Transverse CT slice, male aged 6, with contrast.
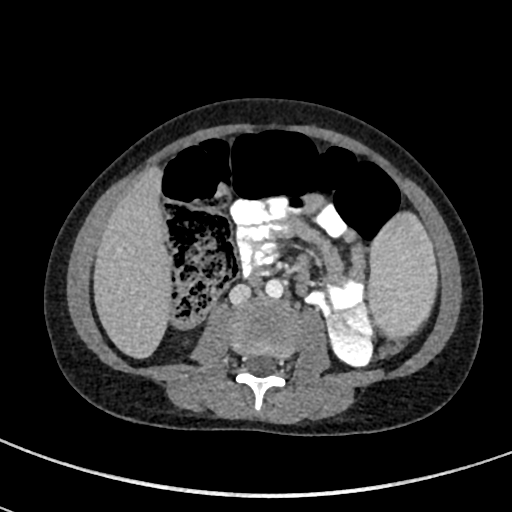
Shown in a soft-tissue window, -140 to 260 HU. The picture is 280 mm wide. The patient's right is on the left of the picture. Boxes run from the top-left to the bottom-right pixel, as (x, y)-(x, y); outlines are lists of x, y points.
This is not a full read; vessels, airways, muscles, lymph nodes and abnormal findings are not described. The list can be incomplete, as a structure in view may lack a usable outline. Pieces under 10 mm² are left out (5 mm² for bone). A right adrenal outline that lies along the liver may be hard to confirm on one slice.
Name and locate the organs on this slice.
[{"structure": "liver", "location": ["outline (153, 167) (158, 168) (156, 199) (165, 268) (166, 326) (154, 351) (148, 357) (135, 358) (115, 344) (102, 324) (94, 298) (94, 272) (111, 210) (136, 178)"]},
{"structure": "large intestine", "location": ["outline (265, 130) (295, 131) (311, 140) (318, 154) (315, 186) (305, 194) (276, 194) (254, 199) (239, 196) (231, 187) (231, 202) (220, 211) (230, 218) (233, 226) (239, 277) (215, 301) (200, 324) (186, 331) (180, 330) (169, 323) (167, 315) (167, 268) (157, 195) (162, 165) (177, 151) (205, 138) (225, 138) (231, 147) (238, 136)", "outline (363, 160) (381, 167) (395, 182) (401, 194) (401, 203) (397, 211) (370, 240) (349, 226) (332, 204) (334, 192)", "outline (405, 337) (409, 340) (409, 342) (398, 353) (387, 359) (381, 359) (378, 356) (377, 348) (384, 339) (395, 339)"]},
{"structure": "small intestine", "location": ["outline (332, 144) (343, 146) (358, 157) (349, 173) (332, 191) (330, 204) (341, 221) (360, 238) (363, 249) (365, 300) (376, 341) (371, 359) (361, 367) (348, 364) (333, 351) (321, 308) (303, 301) (328, 279) (319, 249) (306, 239) (285, 237) (279, 241) (280, 255) (276, 262) (242, 279) (236, 225) (229, 209) (239, 199) (302, 197) (311, 193) (318, 184) (320, 151)"]},
{"structure": "spleen", "location": ["outline (403, 210) (412, 212) (420, 220) (430, 238) (437, 283) (431, 310) (422, 327) (408, 335) (390, 337) (380, 331) (372, 316) (367, 282) (372, 242) (386, 223)"]},
{"structure": "bones", "location": ["outline (241, 373) (248, 373) (257, 378) (266, 378) (268, 376) (273, 375) (281, 377) (285, 383) (282, 386) (273, 385) (267, 388) (261, 398) (261, 405) (259, 409) (256, 409) (256, 396) (252, 388) (248, 384) (238, 382) (236, 380) (236, 377)"]},
{"structure": "skin surface", "location": ["outline (237, 98) (312, 102) (370, 124) (403, 147) (431, 175) (456, 210) (479, 267) (483, 294) (481, 334) (475, 358) (463, 383) (442, 407) (429, 416) (395, 431) (338, 437) (245, 430) (174, 431) (131, 423) (105, 413) (79, 394) (62, 373) (46, 328) (44, 282) (54, 241) (67, 215) (96, 177) (145, 134) (194, 108)"]}]